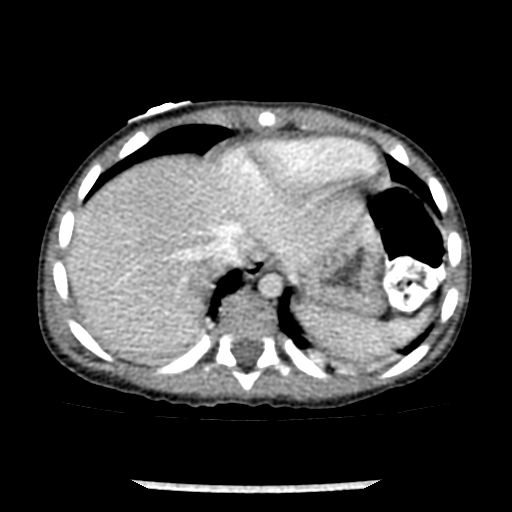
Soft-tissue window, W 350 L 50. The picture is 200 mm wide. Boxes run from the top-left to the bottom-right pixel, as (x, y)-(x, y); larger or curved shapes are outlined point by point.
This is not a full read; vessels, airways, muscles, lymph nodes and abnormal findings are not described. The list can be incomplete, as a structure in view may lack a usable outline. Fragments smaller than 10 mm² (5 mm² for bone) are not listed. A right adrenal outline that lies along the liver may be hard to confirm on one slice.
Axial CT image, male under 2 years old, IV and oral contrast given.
Outlined structures:
Spinal canal: (234, 338)-(261, 362)
Right lung: outline (192, 123) (220, 125) (229, 130) (230, 134) (202, 155) (171, 155) (151, 159) (131, 167) (94, 189) (99, 178) (105, 172) (157, 134) (174, 126); outline (231, 269) (239, 270) (242, 277) (242, 284) (235, 292) (228, 296) (221, 303) (217, 309) (217, 312) (214, 315) (212, 315) (209, 310) (209, 299) (214, 288) (215, 282) (223, 274); 5.6 cm²
Heart: outline (288, 133) (336, 135) (369, 144) (379, 154) (379, 170) (356, 189) (323, 207) (304, 213) (282, 211) (240, 184) (224, 165) (223, 154) (233, 144) (247, 138); 14.2 cm²
Esophagus: (243, 252)-(273, 279)
Liver: outline (170, 156) (190, 156) (217, 162) (251, 196) (292, 216) (317, 212) (352, 195) (360, 196) (364, 206) (359, 219) (339, 241) (318, 260) (298, 269) (284, 263) (251, 234) (213, 239) (205, 247) (202, 257) (224, 264) (208, 287) (200, 330) (188, 344) (170, 355) (152, 360) (133, 359) (109, 349) (86, 324) (72, 291) (70, 249) (80, 215) (106, 184) (139, 164); 47.4 cm²
Spleen: outline (299, 303) (314, 304) (379, 321) (397, 317) (408, 319) (429, 305) (432, 305) (433, 309) (417, 333) (399, 348) (375, 359) (350, 360) (330, 353) (307, 333) (294, 313) (294, 306); 7.2 cm²
Stomach: outline (362, 222) (372, 227) (379, 243) (375, 274) (386, 308) (378, 316) (358, 313) (320, 301) (314, 298) (306, 287) (309, 272) (330, 258); 7.1 cm²
Large intestine: outline (390, 184) (407, 189) (427, 206) (441, 226) (446, 242) (443, 280) (417, 309) (410, 312) (394, 309) (384, 292) (384, 249) (366, 207) (373, 193); 10.8 cm²
Bones: (53, 262)-(67, 298); (59, 212)-(74, 246); outline (70, 321) (80, 325) (90, 335) (101, 350) (110, 357) (110, 359) (105, 359) (86, 347) (71, 330); (78, 165)-(100, 198); (120, 132)-(147, 157); outline (204, 335) (206, 335) (209, 338) (210, 344) (208, 348) (191, 366) (181, 371) (173, 373) (163, 373) (159, 371) (163, 367) (187, 353) (197, 344); (216, 336)-(235, 366); (234, 372)-(259, 389); (257, 338)-(278, 367); outline (287, 340) (290, 340) (291, 343) (304, 356) (307, 360) (307, 365) (310, 370) (315, 374) (324, 375) (324, 377) (317, 377) (300, 369) (295, 364) (285, 348) (285, 343); outline (423, 345) (427, 346) (427, 349) (425, 353) (414, 364) (395, 375) (383, 377) (383, 375) (386, 372) (402, 359); (390, 145)-(408, 164); (429, 178)-(447, 211); (442, 288)-(457, 320); (447, 232)-(461, 265)
Skin surface: outline (217, 100) (304, 101) (355, 112) (397, 130) (436, 165) (457, 200) (465, 222) (471, 255) (471, 286) (459, 333) (448, 353) (432, 370) (401, 387) (334, 409) (195, 408) (161, 403) (96, 385) (70, 371) (52, 354) (38, 319) (37, 268) (44, 230) (61, 191) (100, 144) (140, 114) (167, 104)